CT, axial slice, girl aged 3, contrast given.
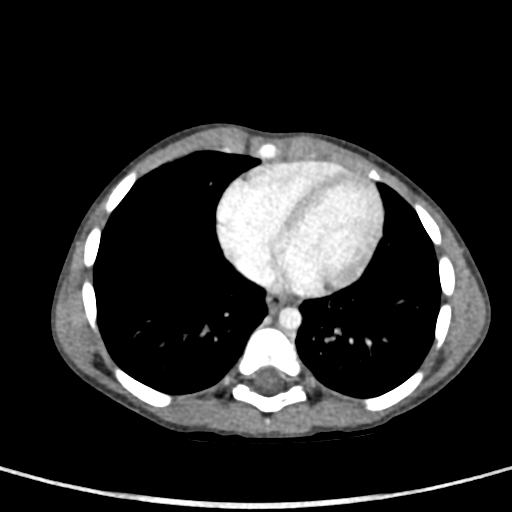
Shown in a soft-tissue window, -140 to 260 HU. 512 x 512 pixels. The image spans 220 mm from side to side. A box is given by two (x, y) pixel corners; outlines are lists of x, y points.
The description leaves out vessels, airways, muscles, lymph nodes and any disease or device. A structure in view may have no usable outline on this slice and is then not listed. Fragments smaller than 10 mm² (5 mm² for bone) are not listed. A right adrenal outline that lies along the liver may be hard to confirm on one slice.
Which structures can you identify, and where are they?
Right lung: outline (199, 152) (245, 156) (256, 162) (233, 176) (221, 190) (213, 210) (213, 234) (220, 258) (242, 280) (261, 291) (259, 298) (265, 313) (249, 332) (237, 358) (214, 383) (194, 391) (174, 393) (137, 379) (112, 356) (98, 322) (94, 267) (102, 235) (114, 211) (134, 185) (155, 170) with a hole (205, 321) (211, 321) (220, 336) (215, 346) (211, 344) (209, 335) (197, 346) (197, 333) with a hole (188, 329) (192, 333) (186, 341) (182, 363) (178, 366) (175, 358) (180, 353) (177, 348) (179, 332) with a hole (165, 337) (171, 340) (156, 354) (153, 351) (155, 345)
Heart: outline (285, 159) (320, 159) (343, 164) (369, 177) (379, 193) (383, 216) (381, 233) (366, 265) (350, 283) (325, 295) (300, 298) (266, 288) (236, 269) (220, 247) (216, 211) (227, 187) (260, 164)
Spinal canal: (252, 366)-(285, 395)
Esophagus: (266, 294)-(295, 316)
Left lung: outline (381, 186) (392, 190) (415, 213) (425, 231) (437, 264) (439, 301) (433, 337) (414, 371) (382, 393) (360, 397) (321, 381) (300, 356) (296, 339) (304, 323) (302, 305) (324, 300) (325, 308) (331, 310) (332, 297) (358, 282) (372, 263) (386, 235) (388, 212) with a hole (340, 322) (344, 324) (344, 332) (356, 338) (354, 347) (343, 339) (329, 347) (323, 344) (321, 338) with a hole (363, 333) (374, 340) (373, 362) (361, 339)
Bones: (82, 285)-(95, 321); (84, 231)-(99, 263); (107, 176)-(133, 208); outline (121, 372) (141, 384) (165, 395) (168, 399) (167, 403) (164, 405) (153, 405) (133, 394) (120, 382) (118, 374); outline (241, 385) (247, 387) (257, 394) (267, 397) (280, 394) (294, 387) (298, 387) (303, 392) (303, 398) (299, 401) (290, 403) (275, 411) (264, 411) (250, 403) (238, 399) (235, 396) (234, 390) (236, 387); (240, 328)-(298, 374); (261, 145)-(274, 157); outline (415, 375) (419, 376) (419, 382) (410, 393) (397, 402) (382, 409) (372, 409) (368, 406) (368, 401) (372, 398) (380, 396) (396, 388); (418, 208)-(439, 241); (436, 307)-(450, 340); (440, 259)-(453, 292)
Skin surface: outline (206, 124) (235, 124) (275, 133) (313, 132) (345, 140) (390, 164) (439, 207) (465, 243) (489, 300) (489, 323) (481, 344) (444, 387) (400, 415) (368, 429) (289, 439) (250, 439) (169, 429) (111, 399) (72, 370) (56, 346) (50, 316) (58, 278) (80, 224) (104, 189) (141, 154) (173, 134)